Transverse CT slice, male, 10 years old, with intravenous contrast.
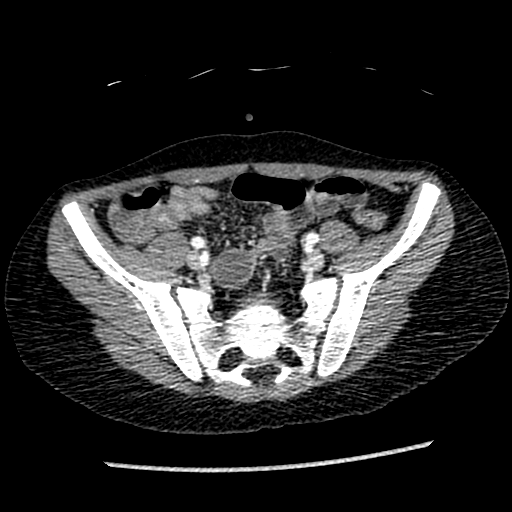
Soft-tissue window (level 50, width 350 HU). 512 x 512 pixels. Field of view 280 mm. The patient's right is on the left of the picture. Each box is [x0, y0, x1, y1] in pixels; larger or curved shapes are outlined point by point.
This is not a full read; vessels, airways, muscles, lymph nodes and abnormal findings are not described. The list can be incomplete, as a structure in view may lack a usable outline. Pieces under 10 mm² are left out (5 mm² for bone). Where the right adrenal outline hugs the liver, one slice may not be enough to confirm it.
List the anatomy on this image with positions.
Large intestine: outline 148,184 157,185 163,193 161,226 149,241 143,245 135,246 121,241 113,234 107,222 107,207 110,199 115,194; [351, 207, 388, 231]
Small intestine: [163, 184, 219, 230]; outline 246,172 304,181 334,175 354,176 366,186 368,198 361,206 332,214 304,227 297,235 287,264 279,264 271,256 263,255 246,284 237,288 221,288 210,273 212,260 229,248 252,247 261,234 261,217 269,208 266,204 244,203 230,195 232,179
Bones: outline 73,201 104,250 123,269 142,280 170,285 169,294 181,312 188,333 190,320 178,300 179,287 209,296 206,311 212,322 223,324 241,310 262,305 276,311 285,323 305,314 308,304 301,290 306,285 334,278 336,294 333,306 323,319 324,328 315,339 309,368 304,369 302,358 287,344 279,345 257,363 246,362 243,351 236,345 220,355 217,367 227,373 242,366 241,375 248,383 242,385 229,379 217,381 206,371 189,334 201,377 197,380 188,377 167,351 141,302 97,265 79,242 62,211; [276, 365, 291, 382]; outline 424,183 432,184 439,190 426,224 413,243 372,282 350,346 340,365 327,375 319,374 322,347 328,324 339,303 343,275 368,269 394,247 408,226
Skin surface: outline 280,130 309,134 379,156 430,162 454,177 489,219 510,262 510,299 494,329 478,346 430,382 374,412 327,422 208,437 152,433 102,417 67,398 30,370 10,326 2,285 18,240 54,191 75,180 119,168 186,139